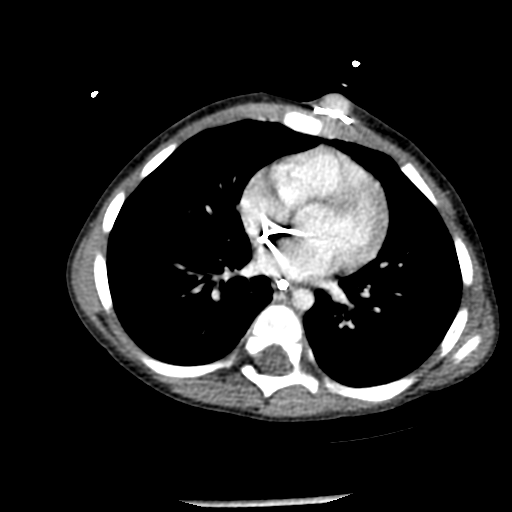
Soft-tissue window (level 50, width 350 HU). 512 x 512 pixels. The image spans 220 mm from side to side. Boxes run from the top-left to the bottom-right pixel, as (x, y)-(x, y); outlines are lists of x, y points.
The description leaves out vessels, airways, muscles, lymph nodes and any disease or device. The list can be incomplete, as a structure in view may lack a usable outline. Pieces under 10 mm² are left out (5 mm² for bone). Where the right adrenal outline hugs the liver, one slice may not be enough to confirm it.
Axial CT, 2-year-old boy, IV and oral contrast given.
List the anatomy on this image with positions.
| Label | Position |
|---|---|
| Spinal canal | outline (269, 345) (280, 346) (286, 351) (290, 360) (290, 366) (286, 372) (273, 376) (262, 372) (256, 367) (256, 358) (258, 354) |
| Right lung | outline (245, 120) (280, 124) (291, 131) (291, 151) (257, 169) (243, 186) (234, 205) (249, 242) (249, 258) (240, 267) (224, 265) (218, 271) (196, 270) (179, 261) (168, 264) (185, 276) (195, 278) (196, 283) (182, 292) (180, 298) (198, 294) (209, 285) (209, 297) (217, 306) (224, 300) (230, 280) (244, 278) (250, 283) (258, 276) (269, 281) (271, 298) (255, 314) (236, 343) (220, 357) (190, 365) (159, 359) (133, 339) (114, 306) (108, 280) (110, 234) (124, 203) (185, 142) (201, 132) |
| Left lung | (300, 135)-(319, 149); outline (334, 141) (381, 152) (396, 164) (439, 215) (453, 243) (461, 276) (457, 309) (432, 351) (403, 375) (372, 385) (348, 385) (328, 374) (317, 361) (304, 327) (304, 317) (316, 302) (316, 293) (320, 290) (334, 304) (342, 307) (338, 314) (333, 315) (340, 317) (337, 327) (340, 330) (356, 328) (352, 318) (357, 306) (340, 284) (341, 280) (376, 259) (390, 227) (390, 208) (381, 181) (349, 153) (337, 147) with a hole (365, 283) (372, 285) (372, 296) (362, 300) (356, 295) (356, 287) (361, 288) |
| Heart | outline (321, 145) (348, 157) (381, 187) (388, 214) (382, 244) (368, 263) (343, 274) (305, 280) (295, 280) (282, 274) (271, 275) (259, 264) (244, 227) (240, 212) (242, 194) (250, 179) (268, 164) |
| Esophagus | (274, 276)-(292, 296) |
| Bones | outline (98, 255) (101, 256) (105, 264) (107, 286) (110, 296) (110, 305) (108, 308) (105, 308) (100, 299) (94, 278) (94, 262); (103, 193)-(123, 231); outline (171, 145) (174, 146) (172, 151) (156, 167) (143, 176) (142, 171) (145, 165) (162, 150); outline (144, 359) (153, 360) (162, 364) (179, 367) (199, 367) (215, 364) (222, 365) (200, 375) (177, 377) (157, 372) (150, 367) (144, 361); outline (282, 305) (293, 313) (299, 323) (301, 334) (296, 342) (301, 347) (298, 370) (317, 382) (317, 389) (314, 392) (301, 383) (295, 383) (278, 388) (269, 395) (265, 395) (263, 390) (242, 371) (244, 367) (250, 366) (259, 375) (273, 377) (286, 376) (294, 371) (295, 367) (290, 361) (288, 353) (280, 344) (271, 343) (255, 353) (251, 353) (246, 347) (248, 340) (254, 335) (254, 325) (259, 316) (270, 306); outline (289, 112) (299, 112) (319, 120) (322, 125) (321, 129) (318, 133) (315, 134) (294, 129) (284, 122) (285, 116); outline (401, 380) (411, 380) (411, 382) (401, 391) (390, 398) (378, 401) (365, 400) (344, 395) (327, 385) (329, 383) (334, 386) (344, 388) (364, 389) (382, 386); outline (407, 164) (410, 164) (413, 167) (428, 187) (435, 199) (435, 203) (402, 170) (402, 168); (442, 310)-(466, 354); (455, 336)-(479, 359); (456, 239)-(472, 283) |
| Skin surface | outline (255, 93) (291, 99) (343, 96) (413, 143) (451, 184) (481, 243) (498, 309) (495, 343) (485, 362) (474, 373) (453, 385) (378, 413) (322, 421) (270, 422) (203, 409) (173, 399) (128, 371) (88, 331) (70, 298) (67, 264) (80, 230) (103, 193) (145, 146) (182, 119) (215, 102) |